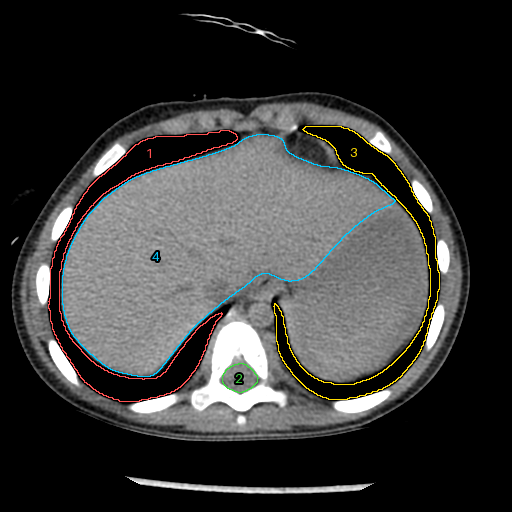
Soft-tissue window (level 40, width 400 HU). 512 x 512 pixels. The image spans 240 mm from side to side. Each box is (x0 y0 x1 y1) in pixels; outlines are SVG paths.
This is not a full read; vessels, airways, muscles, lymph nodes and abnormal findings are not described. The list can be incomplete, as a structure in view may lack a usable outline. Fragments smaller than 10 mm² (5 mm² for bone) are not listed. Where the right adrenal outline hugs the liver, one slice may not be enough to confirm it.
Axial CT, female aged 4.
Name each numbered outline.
1: right lung
2: spinal canal
3: left lung
4: liver
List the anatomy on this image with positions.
| Label | Position |
|---|---|
| Spinal canal | outline M238 363L246 364L254 371L258 378L257 382L251 388L242 392H237L229 389L222 382V375L225 370L230 366Z |
| Right lung | outline M220 130L235 133L237 139L132 175L104 193L89 208L67 244L59 272L61 319L81 350L109 372L129 378L159 376L195 330L210 317L222 313L213 326L198 365L180 387L139 401H119L103 395L80 377L52 329L48 308L50 268L58 241L88 187L135 144L155 136L206 134Z |
| Left lung | outline M305 126L348 128L387 155L429 216L435 236L439 289L419 353L402 375L389 385L347 399H328L317 395L292 374L278 351L274 303L281 311L287 342L299 364L324 382L353 384L376 375L390 365L420 329L430 295L428 255L416 222L396 198L371 173L354 171L343 165L335 149L324 139L304 131Z |
| Esophagus | outline M264 275L270 276L283 282L285 284V289L282 292L274 293L265 300L253 301L247 296L246 289L251 283Z |
| Liver | outline M256 134L281 138L290 153L314 164L341 168L368 178L395 201L356 225L305 277L288 281L268 273L256 276L202 319L153 375L137 376L108 368L73 336L63 310L64 263L81 224L104 197L128 180L223 150Z |
| Stomach | outline M392 207L406 212L423 246L426 294L419 319L403 344L377 369L344 381L320 377L300 361L292 347L285 311L288 288L316 272L363 222Z |
| Skeleton | (36 265 49 303); outline M51 341H54L56 343L73 369L77 382L76 383L70 381L61 372L53 360L49 349V343Z; (52 208 71 239); (94 144 124 174); outline M171 395L175 397L174 402L163 409L146 413L138 412L132 409V406L137 403Z; outline M234 321L247 324L257 334L267 362V376L264 379L258 375L241 353L232 358L218 381L238 394L262 384L284 396L282 405L274 400L259 401L242 411L234 409L223 401H214L200 410L193 405L192 394L204 388L210 381L211 360L217 336L224 326Z; (238 416 244 423); outline M383 391L389 392L385 399L374 406L360 412H344L340 411L335 407V404L337 402L353 400Z; (370 132 390 151); (413 181 432 211); (427 305 444 348); (437 240 449 272) |
| Outer skin contour | outline M290 92L331 94L374 112L411 147L443 191L467 249L469 291L459 330L441 366L412 397L386 415L358 429L321 437L266 438L259 441L172 439L125 429L73 407L44 382L28 360L12 313V280L18 255L44 203L103 132L141 108L174 100L240 99Z |